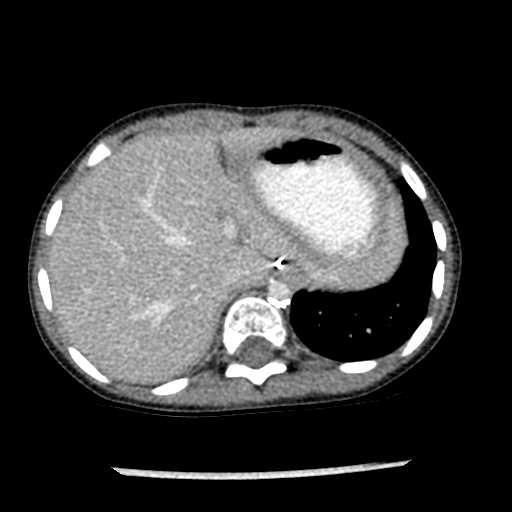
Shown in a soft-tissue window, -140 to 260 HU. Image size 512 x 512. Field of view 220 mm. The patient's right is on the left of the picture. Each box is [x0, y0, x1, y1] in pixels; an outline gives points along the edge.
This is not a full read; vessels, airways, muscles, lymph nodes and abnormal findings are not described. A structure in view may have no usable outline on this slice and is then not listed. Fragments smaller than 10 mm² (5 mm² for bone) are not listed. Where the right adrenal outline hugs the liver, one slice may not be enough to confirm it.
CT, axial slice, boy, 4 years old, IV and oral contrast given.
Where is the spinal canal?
At [236, 336, 272, 366].
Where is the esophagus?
At [280, 264, 304, 289].
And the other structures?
- Liver: outline 158,133 216,136 219,139 219,158 226,175 323,267 310,274 298,261 273,257 266,276 252,286 232,291 224,299 215,318 210,344 190,369 166,381 133,383 106,374 66,336 52,298 49,256 52,240 75,185 128,141
- Stomach: outline 248,127 319,136 355,153 380,186 378,235 373,248 348,259 323,256 301,242 245,189 226,168 220,135 226,130
- Left lung: outline 403,183 421,204 435,242 425,313 407,338 386,353 354,360 323,355 307,345 294,329 292,300 302,292 359,294 391,282 404,263 410,245
- Skeleton: [38, 269, 52, 309]; [45, 200, 62, 234]; outline 70,347 77,350 107,379 107,381 100,381 83,370 72,358 69,352; [88, 144, 110, 165]; [153, 378, 187, 395]; [223, 297, 285, 353]; outline 271,362 282,363 285,366 285,369 282,372 270,374 260,384 254,383 247,377 229,377 226,375 227,369 232,364 244,365 252,369 259,369; [340, 361, 375, 373]; [402, 164, 425, 198]; [402, 318, 431, 355]; [432, 261, 444, 297]; [433, 221, 446, 249]
- Outer skin contour: outline 182,102 246,106 305,103 342,108 380,126 412,155 439,192 455,226 460,247 459,282 451,316 437,342 423,358 389,384 360,397 212,416 160,415 109,401 88,390 57,362 36,328 28,294 28,254 39,210 62,172 101,130 132,112